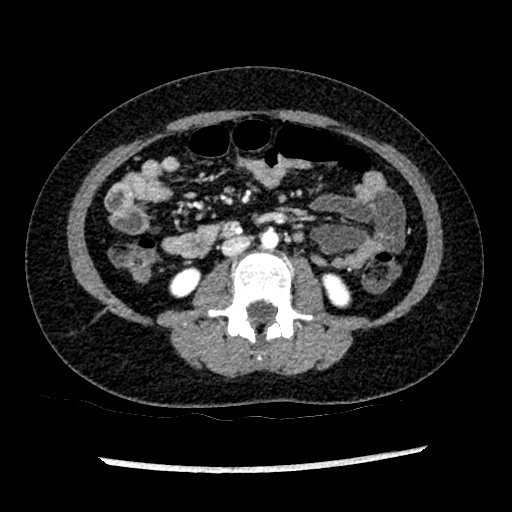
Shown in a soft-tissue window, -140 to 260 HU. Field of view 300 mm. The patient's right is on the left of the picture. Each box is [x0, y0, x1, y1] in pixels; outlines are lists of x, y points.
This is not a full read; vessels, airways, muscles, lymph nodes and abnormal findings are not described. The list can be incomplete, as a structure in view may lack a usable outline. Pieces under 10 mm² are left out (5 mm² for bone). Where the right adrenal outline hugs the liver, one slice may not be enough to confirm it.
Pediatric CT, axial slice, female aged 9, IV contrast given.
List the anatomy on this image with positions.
The small intestine is at outline 167,156 175,157 178,167 174,171 165,171 158,178 173,192 166,200 155,204 147,202 143,207 149,223 152,226 160,226 160,230 155,234 145,231 138,235 132,235 111,226 107,221 111,213 104,206 104,198 111,187 119,182 125,174 138,172 146,160 161,161; outline 217,222 222,222 222,224 208,253 203,258 186,259 180,255 168,253 160,244 160,241 166,236 193,232 197,225 207,225; outline 252,118 266,122 271,128 272,138 279,126 294,122 363,148 371,157 370,166 383,175 404,205 405,243 400,251 377,249 359,268 319,267 310,259 314,252 330,262 353,250 332,254 322,252 310,232 316,226 341,224 371,234 375,232 375,225 370,221 358,221 337,211 315,210 308,206 322,193 352,196 352,188 361,178 359,174 347,176 334,167 316,163 307,169 287,169 285,176 268,188 252,173 236,165 237,151 233,145 221,157 203,157 191,152 184,144 187,137 202,126 221,124 230,127; [291, 231, 304, 243]. Large intestine: [108, 237, 157, 284]; [361, 250, 402, 293]. Right kidney: [169, 267, 200, 298]. Left kidney: [322, 272, 351, 307]. Bones: outline 254,253 267,253 282,261 290,272 291,308 299,314 312,317 295,318 292,321 293,332 288,338 280,335 267,339 267,329 276,322 278,308 263,298 251,301 246,306 247,320 255,338 253,342 239,334 230,335 227,329 229,318 226,315 211,316 208,313 209,310 224,310 232,304 235,269 246,256. Skin surface at outline 239,66 272,66 311,72 376,97 424,135 465,189 477,218 483,249 479,302 471,324 454,352 439,368 415,385 386,397 347,405 271,402 213,408 154,407 123,399 84,379 57,354 42,332 28,294 26,237 38,195 56,164 95,122 127,100 185,76.